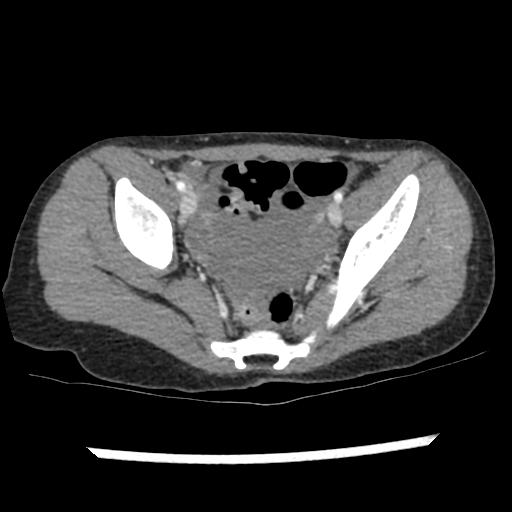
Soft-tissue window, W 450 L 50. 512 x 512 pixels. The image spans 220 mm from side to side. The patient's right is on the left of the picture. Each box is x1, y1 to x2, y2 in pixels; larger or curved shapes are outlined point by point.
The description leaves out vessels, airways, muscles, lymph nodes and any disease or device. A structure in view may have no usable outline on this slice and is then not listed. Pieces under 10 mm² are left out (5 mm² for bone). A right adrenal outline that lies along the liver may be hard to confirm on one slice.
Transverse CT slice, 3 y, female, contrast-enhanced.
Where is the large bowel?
Outline [255, 158, 289, 164, 305, 159, 339, 160, 346, 164, 349, 173, 340, 190, 326, 197, 312, 198, 300, 210, 290, 211, 274, 203, 267, 214, 248, 211, 242, 216, 230, 215, 216, 202, 219, 172, 228, 162]; x1=239 y1=301 x2=255 y2=324.
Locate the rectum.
Outline [275, 291, 285, 291, 291, 295, 293, 299, 293, 314, 291, 319, 283, 327, 269, 328, 260, 326, 256, 322, 258, 311, 265, 299].
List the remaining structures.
Bone: outline [123, 177, 154, 202, 170, 221, 173, 249, 171, 259, 164, 268, 156, 268, 136, 257, 124, 245, 118, 233, 115, 220, 115, 188, 118, 180]; outline [259, 331, 277, 334, 278, 338, 288, 346, 296, 346, 311, 335, 314, 337, 313, 341, 308, 344, 309, 351, 305, 356, 292, 358, 281, 369, 276, 369, 273, 366, 279, 359, 276, 354, 264, 352, 244, 355, 242, 361, 245, 364, 245, 367, 240, 369, 235, 366, 235, 363, 231, 358, 216, 355, 210, 346, 212, 342, 235, 342]; outline [411, 174, 418, 180, 419, 191, 409, 227, 345, 314, 329, 326, 327, 321, 339, 288, 339, 269, 351, 238]
Body surface (skin): outline [214, 132, 295, 132, 410, 139, 429, 144, 445, 154, 477, 191, 493, 238, 493, 290, 474, 330, 448, 353, 404, 369, 336, 383, 270, 384, 218, 393, 148, 389, 105, 381, 90, 374, 68, 355, 38, 349, 20, 340, 1, 302, 1, 282, 24, 215, 45, 179, 73, 154, 101, 140, 121, 136]